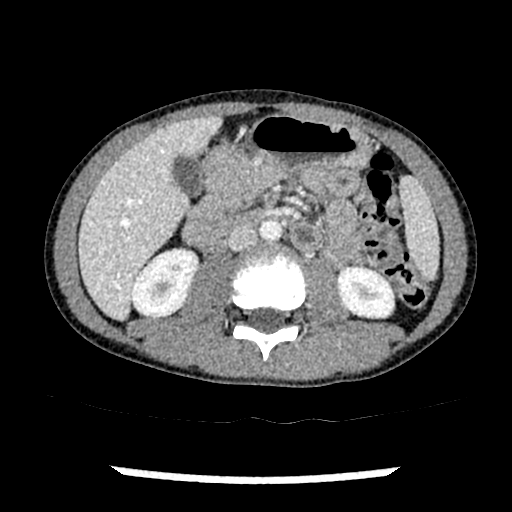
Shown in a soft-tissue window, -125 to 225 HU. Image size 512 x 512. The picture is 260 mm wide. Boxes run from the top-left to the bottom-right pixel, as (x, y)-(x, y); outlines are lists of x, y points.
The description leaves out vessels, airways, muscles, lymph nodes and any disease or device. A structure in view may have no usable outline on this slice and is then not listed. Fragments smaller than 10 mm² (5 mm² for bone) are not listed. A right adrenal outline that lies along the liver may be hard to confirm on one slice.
Pediatric CT, axial slice, male, 9 years old, contrast-enhanced.
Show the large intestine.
Outline (378, 149) (389, 153) (395, 160) (392, 177) (402, 219) (397, 228) (384, 228) (379, 237) (388, 248) (401, 244) (405, 247) (419, 279) (429, 288) (429, 296) (425, 302) (415, 308) (408, 306) (398, 296) (387, 277) (374, 266) (371, 254) (362, 243) (359, 209) (365, 198) (363, 177) (372, 154).
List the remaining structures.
- Liver: outline (208, 116) (219, 116) (223, 123) (201, 151) (194, 155) (178, 150) (167, 163) (169, 179) (187, 198) (188, 206) (173, 233) (137, 272) (130, 289) (128, 314) (125, 319) (116, 320) (96, 304) (80, 272) (79, 234) (90, 197) (104, 174) (138, 142) (170, 124)
- Right kidney: outline (178, 248) (191, 250) (199, 261) (199, 267) (190, 283) (184, 303) (179, 309) (166, 316) (148, 317) (141, 314) (132, 300) (132, 289) (136, 278) (155, 256) (164, 251)
- Gallbladder: (169, 152)-(203, 195)
- Small intestine: outline (218, 144) (252, 150) (287, 175) (266, 187) (252, 204) (226, 215) (189, 245) (182, 241) (181, 236) (190, 206) (200, 200) (205, 192) (202, 159) (209, 149); outline (312, 166) (326, 170) (349, 169) (359, 176) (360, 190) (349, 200) (356, 206) (365, 263) (336, 268) (320, 251) (304, 251) (292, 244) (289, 232) (295, 223) (305, 222) (320, 230) (326, 226) (325, 199) (309, 189) (295, 175) (301, 169); (382, 230)-(399, 246)
- Duodenum: outline (245, 211) (258, 211) (268, 217) (263, 220) (257, 227) (239, 226) (234, 228) (229, 233) (227, 248) (223, 252) (205, 251) (200, 249) (196, 245) (196, 242) (200, 237) (211, 230) (226, 217)
- Stomach: outline (269, 115) (295, 116) (355, 128) (369, 140) (371, 155) (360, 167) (327, 168) (310, 164) (286, 171) (259, 153) (250, 142) (255, 124)
- Left kidney: (337, 266)-(395, 318)
- Spleen: outline (404, 175) (411, 176) (419, 183) (435, 216) (439, 262) (433, 278) (429, 281) (421, 276) (414, 265) (406, 244) (399, 190) (399, 181)
- Bones: outline (279, 256) (287, 262) (295, 264) (301, 272) (305, 292) (302, 302) (291, 309) (280, 309) (268, 305) (245, 308) (236, 304) (234, 297) (237, 291) (234, 282) (238, 274) (256, 264) (270, 264); outline (238, 326) (246, 326) (265, 334) (271, 334) (283, 328) (295, 327) (297, 329) (297, 334) (295, 338) (291, 340) (281, 341) (277, 343) (265, 357) (255, 342) (248, 339) (237, 338) (234, 335) (234, 330)
- Skin surface: outline (238, 89) (298, 92) (381, 114) (421, 139) (452, 176) (473, 224) (477, 253) (475, 279) (469, 299) (454, 323) (406, 362) (374, 377) (314, 387) (216, 383) (165, 372) (105, 351) (81, 336) (58, 309) (45, 272) (46, 230) (56, 198) (81, 159) (108, 133) (137, 116) (193, 96)